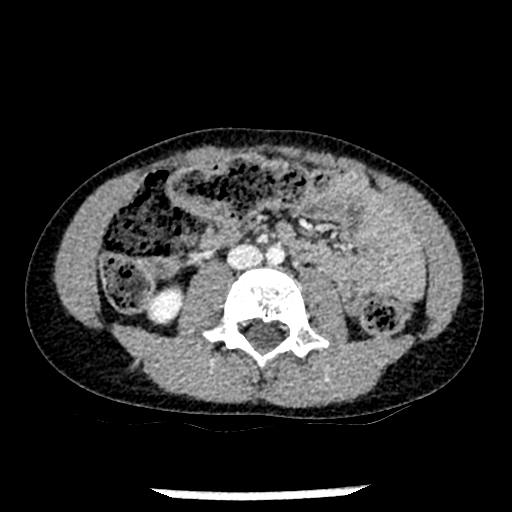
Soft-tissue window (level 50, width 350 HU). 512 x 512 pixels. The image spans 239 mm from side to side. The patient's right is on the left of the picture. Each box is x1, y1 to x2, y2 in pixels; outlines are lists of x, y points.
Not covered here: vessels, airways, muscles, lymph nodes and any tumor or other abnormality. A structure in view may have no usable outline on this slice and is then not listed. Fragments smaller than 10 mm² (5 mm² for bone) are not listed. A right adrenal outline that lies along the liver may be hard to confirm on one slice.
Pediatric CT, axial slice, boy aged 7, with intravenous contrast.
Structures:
| Label | Position |
|---|---|
| Small intestine | outline [158, 261, 178, 264, 180, 267, 175, 275, 170, 279, 165, 281, 158, 281, 152, 274, 149, 263]; outline [182, 167, 186, 168, 171, 183, 169, 189, 174, 194, 183, 198, 220, 207, 229, 220, 241, 225, 243, 237, 239, 242, 226, 248, 199, 248, 204, 238, 206, 228, 214, 221, 207, 215, 176, 204, 170, 199, 166, 192, 166, 182, 169, 176, 175, 170]; outline [339, 170, 365, 174, 372, 185, 397, 205, 412, 226, 425, 255, 425, 287, 419, 300, 368, 286, 358, 292, 354, 299, 354, 314, 350, 316, 340, 293, 324, 271, 314, 263, 293, 258, 279, 241, 276, 227, 284, 221, 300, 235, 337, 252, 357, 253, 350, 242, 339, 238, 341, 228, 337, 223, 298, 213, 303, 205, 325, 193, 331, 186, 329, 173] |
| Large intestine | outline [156, 169, 169, 171, 164, 190, 171, 203, 211, 221, 185, 260, 151, 260, 147, 263, 154, 283, 153, 293, 141, 310, 125, 314, 113, 307, 104, 292, 99, 270, 100, 241, 109, 219, 130, 199, 144, 175]; outline [244, 154, 320, 167, 328, 174, 329, 186, 317, 197, 293, 207, 261, 208, 241, 221, 231, 219, 220, 205, 186, 197, 171, 188, 177, 179, 199, 163]; outline [367, 289, 394, 294, 409, 302, 410, 315, 401, 330, 389, 336, 376, 336, 368, 333, 361, 327, 358, 320, 357, 299, 359, 294] |
| Right kidney | outline [174, 285, 178, 285, 181, 287, 182, 299, 178, 312, 170, 321, 165, 324, 154, 322, 149, 318, 147, 314, 151, 302, 159, 292] |
| Bones | outline [259, 268, 274, 269, 294, 282, 303, 300, 308, 325, 328, 342, 326, 347, 314, 347, 302, 356, 290, 349, 278, 352, 260, 365, 247, 351, 238, 347, 228, 348, 222, 339, 211, 341, 204, 335, 205, 332, 224, 325, 224, 305, 232, 285, 251, 270] with a hole [253, 317, 261, 317, 265, 321, 279, 319, 288, 325, 290, 334, 275, 349, 261, 356, 236, 328, 237, 321] |
| Skin surface | outline [224, 127, 304, 130, 346, 140, 410, 171, 447, 202, 473, 244, 483, 282, 479, 335, 469, 358, 453, 378, 415, 403, 360, 417, 294, 419, 194, 415, 147, 409, 102, 397, 68, 379, 47, 360, 30, 331, 24, 294, 32, 253, 54, 213, 82, 183, 121, 158, 174, 136] |